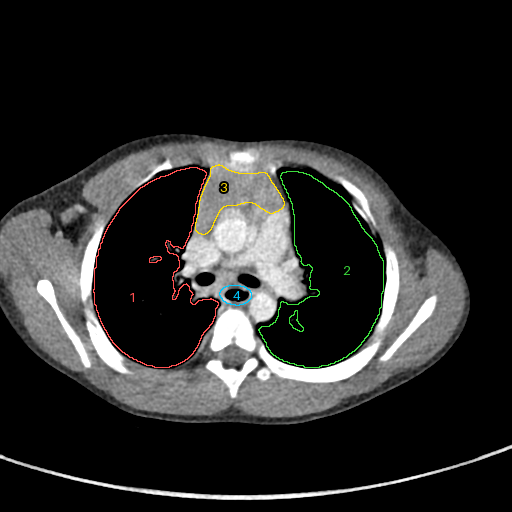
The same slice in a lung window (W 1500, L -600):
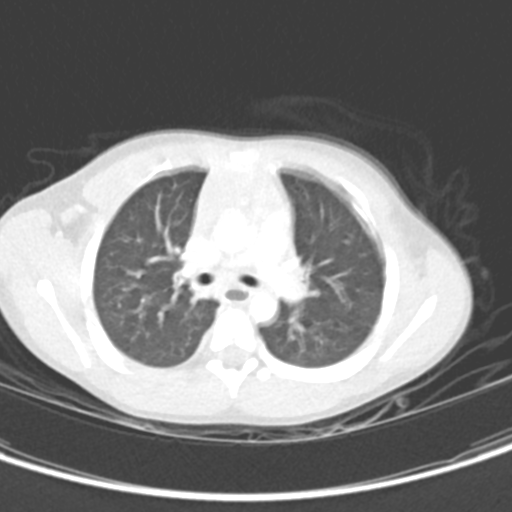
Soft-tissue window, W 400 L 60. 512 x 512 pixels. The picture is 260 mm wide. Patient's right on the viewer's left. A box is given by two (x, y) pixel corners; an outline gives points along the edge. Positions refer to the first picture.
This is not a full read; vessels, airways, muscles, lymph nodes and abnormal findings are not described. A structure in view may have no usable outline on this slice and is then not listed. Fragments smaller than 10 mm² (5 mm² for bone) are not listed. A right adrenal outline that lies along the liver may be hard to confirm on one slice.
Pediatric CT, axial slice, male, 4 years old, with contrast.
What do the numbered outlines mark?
1: right lung
2: left lung
3: thymus
4: esophagus
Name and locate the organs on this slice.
Spinal canal: (220, 344)-(248, 365)
Right lung: outline (189, 167) (202, 169) (206, 175) (185, 245) (180, 248) (173, 247) (167, 240) (165, 243) (167, 250) (176, 254) (179, 260) (179, 267) (172, 277) (175, 290) (172, 298) (186, 283) (193, 294) (190, 299) (193, 304) (211, 298) (218, 305) (212, 323) (187, 359) (169, 367) (154, 367) (122, 352) (104, 329) (94, 304) (96, 256) (108, 225) (119, 208) (140, 187) (160, 176)
Left lung: outline (286, 171) (309, 174) (341, 196) (376, 244) (383, 260) (381, 307) (371, 330) (346, 357) (319, 367) (304, 367) (279, 359) (270, 352) (258, 330) (275, 321) (281, 301) (297, 304) (319, 293) (309, 288) (312, 268) (301, 263) (294, 245) (292, 204) (280, 178) with a hole (296, 310) (296, 320) (303, 328) (301, 331) (289, 322)
Thymus: outline (218, 164) (239, 173) (267, 173) (283, 198) (283, 207) (269, 213) (251, 202) (227, 205) (219, 211) (207, 233) (198, 233) (195, 230) (195, 222) (200, 196) (210, 175) (210, 168)
Esophagus: (219, 285)-(251, 305)
Bones: outline (43, 279) (49, 281) (52, 285) (56, 303) (61, 314) (83, 345) (90, 362) (90, 365) (88, 367) (86, 367) (82, 362) (80, 355) (63, 328) (56, 312) (49, 302) (38, 292) (37, 284) (40, 280); outline (101, 226) (101, 234) (93, 261) (90, 289) (88, 295) (83, 300) (79, 285) (81, 266) (86, 248) (96, 231); outline (88, 311) (96, 318) (97, 323) (106, 338) (122, 358) (121, 364) (127, 371) (126, 372) (119, 371) (110, 366) (98, 354) (91, 341) (90, 333) (86, 322) (88, 317); outline (167, 161) (169, 162) (171, 166) (170, 167) (156, 171) (143, 181) (158, 166) (162, 165); outline (251, 358) (255, 359) (257, 364) (252, 370) (246, 374) (239, 384) (234, 397) (230, 394) (230, 389) (224, 381) (206, 367) (211, 360) (218, 360) (225, 370) (233, 369) (239, 372) (243, 368) (246, 361); (211, 308)-(255, 351); (230, 152)-(254, 168); outline (377, 341) (379, 341) (377, 348) (368, 361) (356, 372) (343, 379) (329, 382) (310, 382) (281, 377) (271, 370) (266, 379) (263, 380) (258, 377) (258, 372) (260, 370) (269, 369) (259, 352) (262, 346) (271, 357) (284, 364) (304, 369) (320, 369) (339, 364); outline (341, 179) (353, 185) (363, 194) (367, 201) (369, 213) (373, 220) (366, 213) (360, 201) (345, 187); outline (389, 249) (393, 252) (397, 261) (399, 283) (397, 296) (391, 317) (383, 329) (379, 331) (378, 325) (382, 317) (384, 295) (387, 282) (387, 250); outline (432, 296) (435, 296) (435, 304) (430, 315) (402, 342) (389, 358) (386, 360) (382, 360) (381, 357) (407, 328) (425, 301)
Skin surface: outline (163, 133) (197, 133) (233, 139) (305, 139) (342, 148) (364, 159) (388, 181) (410, 210) (442, 239) (461, 265) (469, 287) (469, 312) (456, 341) (434, 364) (408, 381) (340, 413) (291, 424) (187, 423) (139, 417) (110, 404) (52, 367) (35, 354) (1, 317) (1, 214) (67, 178) (109, 150) (137, 138)